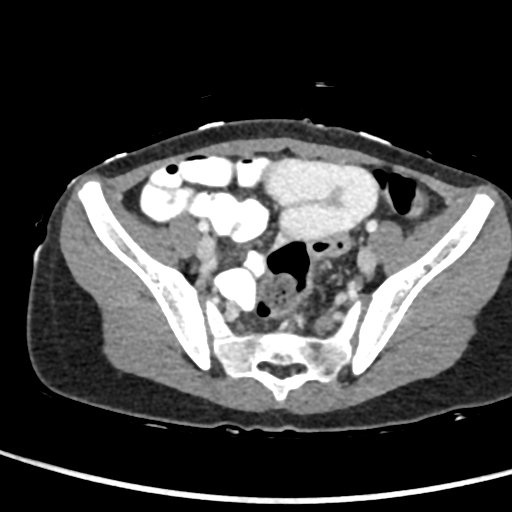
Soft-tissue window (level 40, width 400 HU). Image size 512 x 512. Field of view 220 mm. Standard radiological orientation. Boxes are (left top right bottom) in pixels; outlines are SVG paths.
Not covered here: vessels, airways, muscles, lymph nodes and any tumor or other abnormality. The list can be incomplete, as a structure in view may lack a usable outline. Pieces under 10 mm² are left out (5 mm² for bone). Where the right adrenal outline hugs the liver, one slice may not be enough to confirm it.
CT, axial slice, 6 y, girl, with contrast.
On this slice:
| Structure | Location |
|---|---|
| Small intestine | outline M196 153L215 154L232 162L244 157L262 156L273 161L300 158L360 166L375 183L377 204L353 227L315 238H292L274 246L272 244L279 230L280 207L261 183L255 187H240L234 176L225 186H209L188 180H184L182 186L191 187L196 192H226L238 201L252 198L261 203L268 211V221L264 231L253 239L237 242L220 236L205 217H195L186 212L166 222L145 215L140 208V196L150 176L159 168Z; outline M216 249L218 252V263L212 272L214 275L241 266L250 250H254L263 256V273L257 282L253 306L250 310L240 307L233 300L223 296L218 287L200 273V267Z |
| Rectum | (255 276 300 319) |
| Large intestine | outline M337 232H345L347 234L351 243L350 248L341 255L322 257L315 262L312 287L304 297L295 290V282L290 275L271 276L266 272V256L274 248L292 240H316Z; (372 167 428 217) |
| Skeleton | outline M90 181L99 184L109 209L132 240L151 258L179 272L196 291L209 350L207 369L201 368L184 349L142 279L96 234L78 195Z; outline M208 301L214 303L224 324L237 338L283 333L320 341L336 335L358 301L359 314L348 340L351 354L335 379H308L298 387L289 389L285 397L279 400L258 379L243 375L234 377L228 373L214 351L215 337L206 312Z with a hole M261 360L280 364L297 361L305 363L309 369L305 374L280 380L255 367Z; outline M477 194H485L493 205L473 241L461 255L421 288L370 364L360 373H354L352 360L374 292L390 276L425 255L460 219Z |
| Outer skin contour | outline M252 118H304L367 132L481 176L510 192V399L462 413L378 429L321 433L239 432L149 423L69 399L52 391L40 380L30 361L26 341L32 262L50 212L67 185L80 173L116 154L211 122Z |